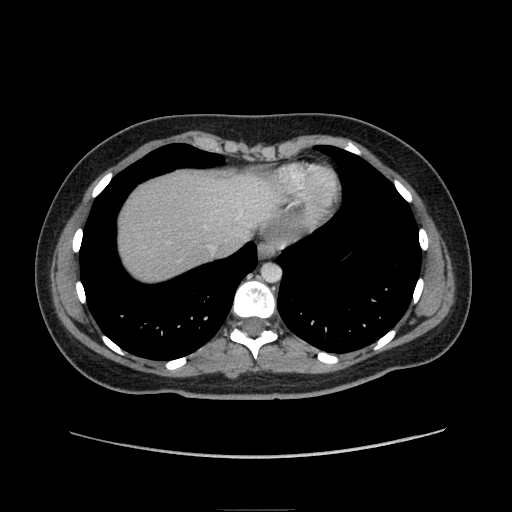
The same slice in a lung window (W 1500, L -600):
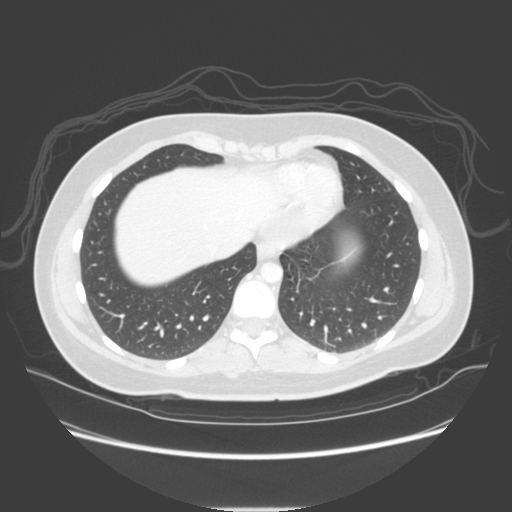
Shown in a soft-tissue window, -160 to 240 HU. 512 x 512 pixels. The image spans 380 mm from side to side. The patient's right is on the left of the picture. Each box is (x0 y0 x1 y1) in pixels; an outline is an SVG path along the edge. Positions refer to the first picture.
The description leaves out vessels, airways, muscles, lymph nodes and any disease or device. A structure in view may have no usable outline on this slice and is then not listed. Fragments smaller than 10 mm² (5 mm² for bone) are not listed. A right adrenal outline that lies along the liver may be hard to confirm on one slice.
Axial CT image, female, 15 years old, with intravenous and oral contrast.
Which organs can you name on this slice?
Right lung, liver, spinal canal, esophagus, heart and left lung.
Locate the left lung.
Outline M321 146H334L358 156L393 185L409 206L421 250L419 274L403 314L381 336L342 353L321 349L298 336L284 322L278 310L283 272L278 257L322 227L343 206L338 166L330 155L320 150Z with a hole M348 245L354 246L356 251L350 259L340 262Z.
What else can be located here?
- Right lung: outline M169 144H188L198 150L218 154L223 161L206 167H176L135 185L115 216V252L124 272L138 284L155 286L199 266L227 258L250 242L255 245L257 262L237 284L231 306L219 328L202 345L173 359H151L123 349L101 329L86 300L80 275V248L96 197L117 174Z
- Liver: outline M234 167H253L267 176L296 227L294 241L274 243L260 231L235 251L200 263L169 279L149 282L133 277L120 257L117 231L120 211L133 190L144 182L177 170Z
- Spinal canal: (242 316 263 335)
- Esophagus: (256 262 261 273)
- Heart: outline M307 152L322 153L333 160L339 177L340 192L331 207L312 221L300 223L281 199L275 185V175L282 163Z
- Bones: (72 229 81 251); (76 282 85 302); (92 174 111 195); (103 337 121 353); (167 358 185 370); outline M235 329L241 332L247 338L253 340L260 337L264 331H270L274 333L277 337L272 341L262 344L258 349L257 355L254 357L251 350L246 345L234 341L230 337L231 333Z; (234 282 274 317); (318 352 336 364); (346 143 359 153); (375 331 394 349); (395 181 411 200); (414 280 423 302); (419 230 428 249)
- Skin surface: outline M304 112L347 116L392 134L417 151L446 186L465 230L471 262L469 309L463 327L450 347L421 365L397 369L340 391L295 399H204L175 393H125L100 385L77 370L60 351L45 324L34 278L42 225L56 193L74 166L110 136L153 118L180 114L253 116Z